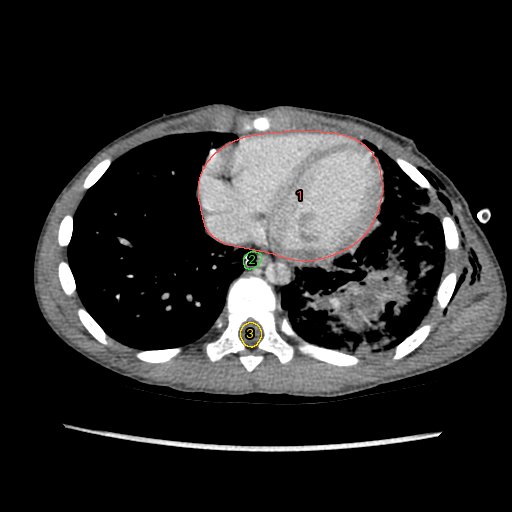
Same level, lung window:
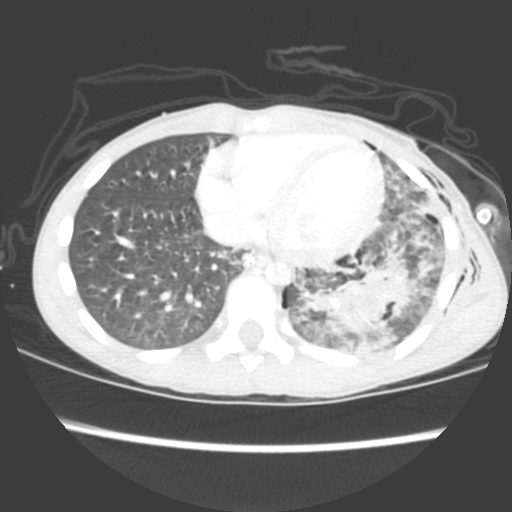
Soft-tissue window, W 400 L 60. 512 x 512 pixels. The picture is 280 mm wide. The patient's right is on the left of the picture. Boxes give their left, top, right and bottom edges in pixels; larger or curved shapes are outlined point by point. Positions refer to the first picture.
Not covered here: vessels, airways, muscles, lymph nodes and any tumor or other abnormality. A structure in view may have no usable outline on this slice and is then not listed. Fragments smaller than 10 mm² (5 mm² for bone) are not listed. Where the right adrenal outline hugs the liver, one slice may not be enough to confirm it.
CT, axial slice, male aged 7, IV contrast given.
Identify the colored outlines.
1: heart
2: esophagus
3: spinal canal
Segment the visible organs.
Right lung: outline (195, 132) (222, 132) (235, 136) (209, 150) (201, 166) (195, 196) (204, 231) (220, 244) (245, 251) (243, 270) (229, 284) (219, 315) (201, 337) (179, 347) (137, 349) (111, 337) (87, 311) (78, 295) (67, 255) (74, 229) (74, 214) (87, 190) (121, 155) (151, 140); about 78.9 cm² on this slice
Heart: outline (284, 131) (343, 134) (364, 144) (375, 157) (382, 182) (379, 208) (370, 228) (350, 247) (320, 259) (294, 260) (223, 243) (205, 228) (198, 200) (198, 181) (210, 157) (239, 138); about 59.0 cm² on this slice
Spinal canal: outline (248, 322) (253, 322) (257, 324) (261, 330) (261, 337) (259, 341) (256, 345) (252, 347) (245, 345) (240, 337) (240, 330) (242, 326)
Esophagus: left=243, top=251, right=262, bottom=269
Left lung: outline (366, 142) (385, 150) (415, 183) (427, 190) (441, 219) (447, 258) (433, 306) (423, 322) (389, 351) (373, 353) (360, 350) (352, 353) (299, 339) (282, 313) (276, 289) (289, 280) (295, 267) (323, 266) (352, 251) (375, 226) (382, 201) (382, 170) with a hole (384, 270) (394, 271) (402, 277) (404, 291) (366, 322) (349, 324) (330, 307) (329, 299) (336, 293) (350, 284) (363, 283) (372, 272); about 48.5 cm² on this slice
Skeleton: outline (66, 216) (69, 216) (72, 220) (71, 236) (66, 244) (61, 245) (58, 241) (58, 231) (62, 220); outline (61, 263) (66, 264) (69, 268) (75, 284) (74, 289) (69, 294) (64, 291) (59, 280) (58, 268); outline (80, 310) (86, 312) (101, 328) (104, 334) (104, 339) (106, 342) (105, 343) (102, 343) (93, 336) (82, 323) (78, 313); left=84, top=160, right=109, bottom=187; outline (167, 349) (175, 349) (177, 350) (177, 352) (167, 361) (164, 362) (148, 362) (141, 359) (138, 356) (140, 353) (146, 351); outline (250, 277) (258, 278) (267, 284) (274, 296) (275, 307) (271, 313) (275, 332) (292, 350) (292, 356) (286, 362) (280, 361) (273, 352) (259, 347) (264, 337) (264, 331) (261, 324) (252, 317) (243, 321) (237, 331) (237, 336) (244, 346) (242, 350) (225, 353) (214, 361) (208, 355) (206, 349) (208, 344) (218, 341) (228, 327) (230, 315) (228, 297) (231, 288) (239, 279); left=240, top=355, right=261, bottom=371; left=253, top=118, right=269, bottom=130; left=282, top=320, right=291, bottom=333; outline (308, 346) (314, 346) (347, 354) (353, 356) (356, 359) (356, 362) (346, 366) (330, 364) (315, 356) (307, 348); outline (424, 326) (429, 327) (428, 334) (424, 340) (405, 355) (397, 359) (395, 358) (397, 347) (404, 340); outline (399, 159) (412, 165) (425, 178) (429, 185) (427, 187) (421, 186) (414, 181) (402, 169) (398, 163); outline (452, 273) (455, 275) (456, 278) (453, 291) (447, 303) (442, 307) (437, 297) (438, 290) (445, 278); outline (447, 217) (453, 222) (458, 235) (458, 245) (455, 248) (449, 248) (446, 245) (443, 221)
Outer skin contour: outline (214, 104) (245, 109) (298, 106) (348, 114) (389, 128) (411, 140) (441, 177) (486, 215) (487, 237) (508, 292) (503, 317) (493, 334) (465, 357) (434, 371) (348, 395) (312, 398) (211, 395) (148, 385) (110, 371) (68, 345) (46, 321) (34, 290) (34, 257) (38, 238) (55, 200) (78, 171) (116, 139) (156, 118)